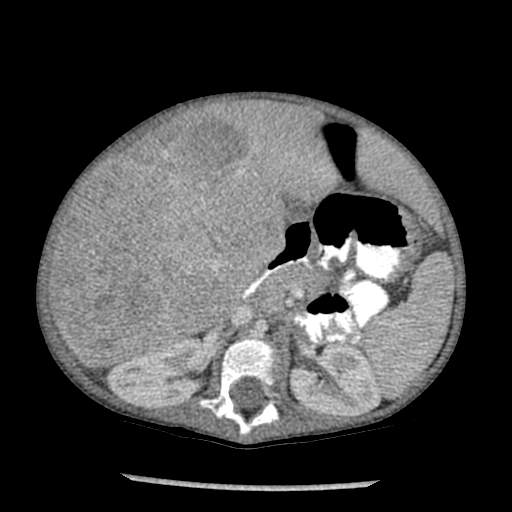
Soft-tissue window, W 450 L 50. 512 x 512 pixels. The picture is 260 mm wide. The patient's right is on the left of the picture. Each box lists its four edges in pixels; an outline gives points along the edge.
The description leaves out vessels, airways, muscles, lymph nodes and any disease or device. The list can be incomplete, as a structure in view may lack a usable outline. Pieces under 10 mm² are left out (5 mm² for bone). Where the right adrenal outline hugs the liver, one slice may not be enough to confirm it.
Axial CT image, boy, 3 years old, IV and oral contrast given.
Structures:
Spinal canal at left=232, top=377, right=267, bottom=410. Liver: outline (235, 98) (290, 102) (321, 111) (325, 118) (319, 133) (342, 178) (312, 204) (294, 192) (284, 195) (281, 201) (285, 219) (282, 249) (208, 324) (193, 333) (107, 365) (82, 363) (58, 330) (48, 303) (49, 276) (56, 242) (80, 185) (102, 161) (163, 120) (199, 104); outline (358, 125) (368, 125) (383, 133) (417, 167) (439, 207) (444, 240) (421, 215) (405, 203) (363, 184) (355, 166); about 139.2 cm² on this slice. Gallbladder: left=284, top=196, right=308, bottom=222; about 1.3 cm² on this slice. Spleen at outline (438, 250) (447, 252) (454, 273) (452, 310) (446, 336) (423, 373) (399, 394) (387, 398) (364, 350) (364, 329) (375, 315) (407, 297) (418, 263); about 20.3 cm² on this slice. The stomach is at outline (335, 190) (388, 198) (401, 209) (409, 229) (411, 248) (401, 267) (389, 278) (378, 280) (369, 277) (352, 264) (336, 260) (318, 248) (311, 226) (312, 212) (325, 195); about 17.4 cm² on this slice. Pancreas: outline (294, 266) (313, 266) (320, 269) (327, 278) (326, 284) (322, 287) (313, 287) (305, 284) (296, 285) (282, 297) (271, 311) (266, 313) (259, 311) (256, 308) (256, 298) (264, 284) (278, 272); about 4.3 cm² on this slice. The duodenum is at outline (305, 221) (307, 221) (310, 226) (311, 248) (309, 258) (306, 261) (292, 263) (274, 270) (256, 291) (246, 296) (245, 293) (254, 279) (283, 249) (285, 244) (286, 227) (292, 223); about 4.0 cm² on this slice. The small intestine is at outline (349, 268) (380, 285) (387, 294) (388, 302) (364, 323) (358, 341) (311, 345) (284, 324) (279, 315) (280, 306) (286, 296) (297, 288) (327, 291); about 13.6 cm² on this slice. Large intestine: left=327, top=122, right=355, bottom=178; about 3.1 cm² on this slice. The right kidney is at outline (198, 338) (211, 344) (213, 355) (207, 365) (192, 377) (199, 383) (199, 387) (181, 403) (164, 408) (143, 408) (121, 398) (109, 386) (107, 373) (117, 364); about 12.8 cm² on this slice. Left kidney: outline (329, 344) (354, 347) (367, 360) (380, 394) (379, 402) (369, 411) (356, 415) (321, 414) (306, 407) (293, 393) (290, 383) (292, 370) (313, 366); about 12.3 cm² on this slice. The skeleton is at outline (246, 339) (260, 341) (271, 349) (270, 364) (265, 370) (265, 376) (271, 383) (266, 383) (259, 376) (245, 374) (230, 384) (228, 395) (233, 405) (232, 411) (249, 428) (246, 432) (241, 433) (240, 425) (237, 421) (224, 414) (219, 417) (210, 407) (203, 406) (200, 402) (202, 400) (216, 400) (219, 398) (226, 352) (234, 344); left=252, top=405, right=277, bottom=425. The outer skin contour is at outline (241, 91) (308, 96) (376, 124) (415, 156) (449, 208) (465, 270) (465, 306) (459, 336) (449, 359) (432, 383) (404, 408) (381, 421) (321, 435) (255, 444) (234, 443) (141, 421) (101, 406) (74, 385) (46, 345) (36, 309) (38, 265) (56, 210) (79, 174) (114, 140) (157, 112) (193, 98).